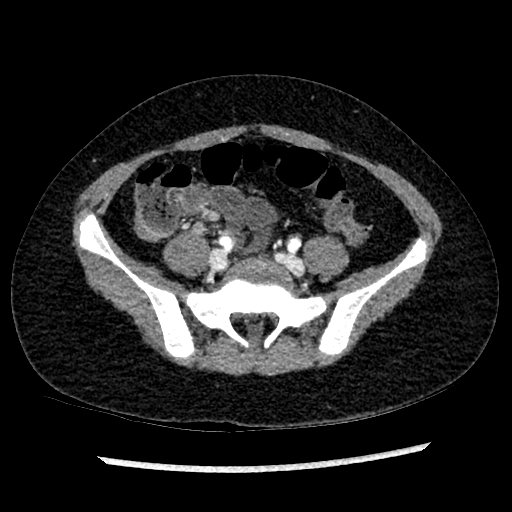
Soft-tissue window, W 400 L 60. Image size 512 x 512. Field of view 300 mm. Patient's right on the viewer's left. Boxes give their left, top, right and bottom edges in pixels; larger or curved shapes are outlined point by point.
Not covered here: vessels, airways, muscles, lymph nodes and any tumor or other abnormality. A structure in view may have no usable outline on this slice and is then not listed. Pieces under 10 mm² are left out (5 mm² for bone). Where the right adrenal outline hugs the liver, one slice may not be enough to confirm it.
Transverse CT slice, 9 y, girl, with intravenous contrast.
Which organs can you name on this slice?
Small intestine and large intestine.
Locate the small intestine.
Outline (224, 187) (235, 188) (245, 196) (259, 197) (276, 208) (279, 213) (279, 218) (271, 230) (269, 241) (253, 253) (241, 254) (236, 252) (234, 240) (226, 227) (222, 213) (218, 209) (208, 206) (210, 190).
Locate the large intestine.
Outline (153, 161) (160, 161) (169, 166) (178, 162) (186, 164) (208, 193) (207, 203) (201, 211) (194, 215) (182, 215) (174, 230) (159, 241) (143, 239) (134, 230) (135, 179) (139, 171); outline (226, 140) (274, 146) (294, 144) (324, 154) (343, 174) (344, 194) (353, 204) (352, 217) (367, 228) (364, 241) (358, 246) (351, 246) (340, 233) (327, 230) (323, 224) (324, 208) (318, 204) (312, 191) (281, 183) (270, 169) (258, 168) (242, 173) (229, 185) (218, 186) (208, 182) (200, 169) (199, 153) (206, 146).
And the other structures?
- Bones: outline (91, 214) (95, 217) (111, 250) (133, 274) (151, 286) (168, 291) (175, 296) (193, 344) (194, 349) (188, 356) (177, 357) (167, 350) (158, 317) (149, 297) (128, 274) (110, 259) (80, 245) (80, 223); outline (235, 279) (256, 285) (276, 285) (296, 299) (320, 297) (325, 302) (325, 309) (298, 326) (284, 327) (267, 347) (264, 342) (277, 327) (279, 317) (274, 312) (266, 311) (232, 312) (229, 321) (234, 331) (247, 342) (245, 346) (221, 328) (209, 327) (203, 323) (186, 301) (191, 293) (216, 292); outline (419, 239) (426, 244) (425, 258) (391, 277) (363, 303) (352, 325) (347, 344) (339, 353) (327, 354) (323, 352) (319, 348) (321, 339) (338, 300) (342, 296) (364, 288) (388, 274) (404, 259)
- Skin surface: outline (234, 74) (303, 78) (358, 98) (384, 115) (426, 152) (464, 196) (491, 247) (499, 298) (487, 343) (474, 363) (452, 385) (418, 402) (364, 419) (290, 429) (253, 429) (225, 424) (167, 423) (109, 413) (61, 394) (33, 368) (14, 325) (10, 285) (18, 246) (49, 184) (68, 161) (102, 130) (144, 100) (186, 82)